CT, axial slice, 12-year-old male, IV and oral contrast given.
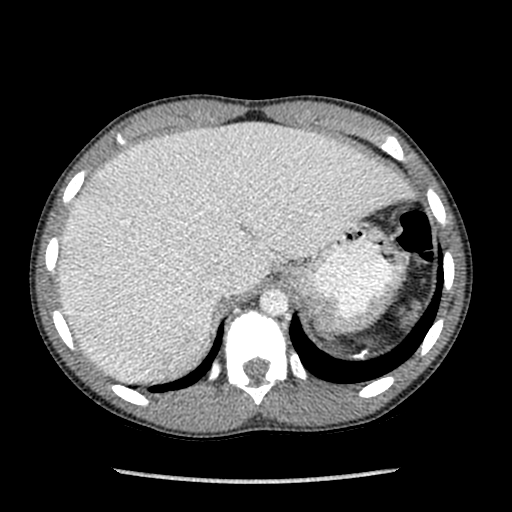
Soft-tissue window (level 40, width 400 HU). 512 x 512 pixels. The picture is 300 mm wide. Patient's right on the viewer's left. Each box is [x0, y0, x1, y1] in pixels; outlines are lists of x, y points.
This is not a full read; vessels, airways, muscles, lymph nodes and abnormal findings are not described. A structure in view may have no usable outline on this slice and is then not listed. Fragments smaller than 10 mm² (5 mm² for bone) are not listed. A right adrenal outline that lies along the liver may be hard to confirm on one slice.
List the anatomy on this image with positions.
Liver: outline 252,121 298,128 341,142 396,171 411,189 413,197 362,215 307,255 277,261 256,290 219,303 211,313 207,346 200,359 185,372 143,384 125,383 108,376 83,350 66,321 60,302 60,252 66,219 74,200 105,162 134,144 177,132. The right lung is at outline 216,342 218,342 217,351 206,371 192,383 184,386 179,386 178,382 180,380 198,369 212,351. Spinal canal at [244, 359, 266, 377]. Stomach at outline 359,221 378,228 404,257 407,269 393,300 373,322 359,331 322,337 308,317 296,290 277,271 286,262 317,253. Left lung at outline 437,293 439,300 435,315 418,345 407,358 376,377 349,382 330,381 319,377 302,362 290,336 290,326 293,319 296,319 307,339 328,356 343,362 376,360 389,354 406,339. Large intestine: [393, 205, 434, 264]. The bones are at [46, 239, 57, 269]; outline 56,312 61,314 67,325 71,336 70,346 66,344 56,329 54,324 54,314; outline 79,173 83,174 83,181 78,190 67,201 64,199 64,191 73,177; outline 114,386 123,386 137,392 146,400 146,403 141,405 124,399 114,391; [212, 366, 218, 376]; outline 244,314 251,314 276,323 285,343 287,359 285,376 282,379 274,380 257,403 244,389 232,383 228,376 226,355 228,331 232,323 with a hole 256,356 269,362 266,373 268,382 257,388 251,388 247,385 248,379 242,365; [290, 355, 304, 377]; outline 382,378 390,378 392,380 391,384 385,390 369,397 364,397 361,395 362,390 366,386; [382, 136, 402, 158]; outline 438,321 441,322 441,331 433,345 426,352 423,352 422,345 424,339 431,327; outline 429,191 432,191 438,197 443,206 445,212 445,220 443,222 440,221 434,215 430,207 428,202; [444, 254, 453, 287]. Skin surface at outline 186,94 249,99 315,95 361,104 401,127 444,181 459,210 469,241 472,264 469,305 459,333 438,367 386,414 358,427 332,433 258,431 209,441 177,439 117,417 99,406 67,377 48,351 36,325 29,285 32,243 48,195 73,158 113,119 141,104.